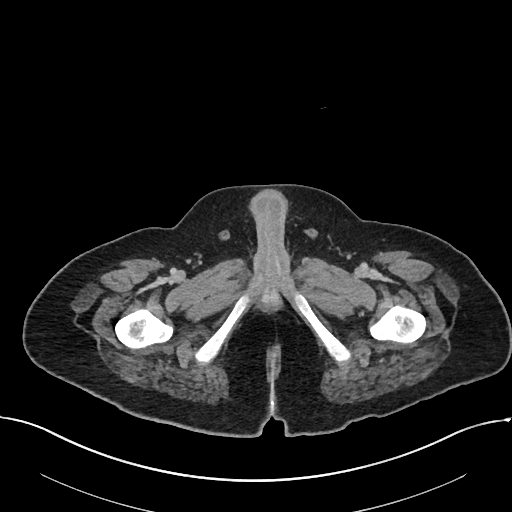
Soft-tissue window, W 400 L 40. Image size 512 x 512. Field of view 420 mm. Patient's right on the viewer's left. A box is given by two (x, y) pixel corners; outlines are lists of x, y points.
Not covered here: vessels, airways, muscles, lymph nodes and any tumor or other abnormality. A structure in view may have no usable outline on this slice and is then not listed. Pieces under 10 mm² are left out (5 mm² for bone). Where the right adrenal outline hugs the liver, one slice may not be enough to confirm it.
Axial CT, 15 y, male, with contrast.
Outlined structures:
Right proximal femur at outline (141, 309) (148, 310) (163, 323) (172, 327) (173, 333) (167, 341) (155, 342) (144, 347) (132, 348) (125, 345) (118, 339) (115, 332) (116, 323) (122, 317). Left proximal femur: outline (393, 306) (401, 306) (414, 310) (425, 317) (425, 330) (420, 337) (411, 342) (400, 342) (392, 339) (377, 340) (371, 335) (370, 327). Other bones: outline (240, 299) (243, 300) (243, 309) (240, 314) (229, 329) (215, 353) (206, 361) (201, 361) (197, 358) (197, 353) (222, 326) (232, 312) (236, 303); outline (301, 296) (305, 299) (310, 309) (321, 324) (348, 352) (349, 355) (347, 358) (337, 359) (326, 346) (300, 309) (300, 306) (302, 304) (302, 301) (300, 299). Skin surface at outline (250, 184) (297, 184) (316, 188) (338, 198) (361, 218) (421, 230) (462, 252) (493, 287) (510, 314) (510, 361) (488, 377) (454, 387) (388, 415) (360, 419) (333, 433) (290, 435) (277, 421) (270, 421) (252, 437) (223, 437) (131, 415) (51, 375) (29, 357) (22, 339) (26, 314) (38, 293) (65, 264) (131, 232) (172, 226) (203, 196) (215, 190).